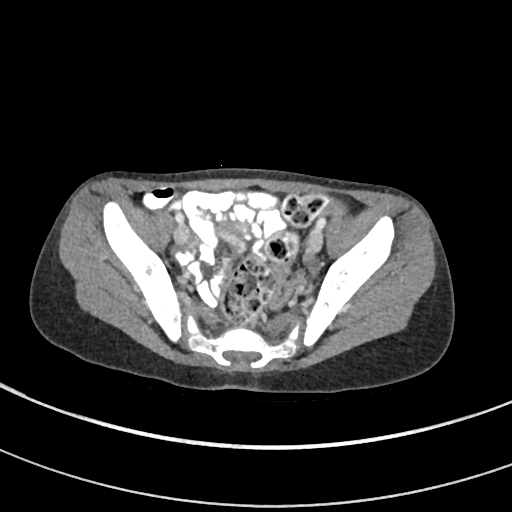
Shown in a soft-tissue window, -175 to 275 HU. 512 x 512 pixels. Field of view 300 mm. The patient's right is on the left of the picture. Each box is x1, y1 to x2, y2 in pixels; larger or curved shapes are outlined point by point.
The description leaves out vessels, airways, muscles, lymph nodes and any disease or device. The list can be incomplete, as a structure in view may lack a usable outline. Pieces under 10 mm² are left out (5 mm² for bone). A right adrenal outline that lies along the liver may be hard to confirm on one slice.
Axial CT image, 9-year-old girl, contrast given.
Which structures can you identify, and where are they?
The small intestine is at outline [189, 190, 211, 193, 253, 190, 273, 194, 279, 200, 279, 212, 288, 226, 276, 230, 263, 242, 261, 249, 267, 261, 250, 252, 234, 263, 221, 285, 216, 309, 209, 307, 198, 295, 190, 273, 176, 261, 171, 251, 172, 247, 184, 244, 191, 234, 182, 200]. Large intestine at x1=141 y1=185 x2=182 y2=212; outline [291, 193, 323, 193, 329, 195, 331, 200, 312, 223, 298, 229, 300, 242, 294, 262, 291, 264, 280, 264, 271, 261, 266, 256, 263, 246, 277, 231, 282, 229, 297, 229, 287, 222, 280, 207, 283, 197]. Rectum at outline [249, 254, 259, 257, 279, 282, 275, 292, 256, 318, 249, 325, 240, 327, 228, 322, 222, 316, 220, 299, 222, 288, 230, 272, 239, 261]. Gonad (ovary): x1=307 y1=259 x2=321 y2=273. Skeleton at outline [109, 202, 119, 206, 130, 227, 165, 266, 180, 313, 181, 334, 175, 341, 156, 320, 137, 282, 108, 242, 103, 211]; outline [189, 316, 195, 322, 198, 332, 207, 340, 215, 340, 230, 330, 243, 328, 257, 334, 271, 347, 283, 344, 297, 326, 297, 337, 293, 340, 295, 349, 287, 357, 272, 358, 261, 367, 251, 366, 253, 362, 256, 362, 262, 357, 258, 351, 225, 350, 222, 352, 222, 357, 229, 362, 229, 365, 223, 365, 218, 363, 209, 354, 191, 348, 188, 340, 192, 334, 187, 326]; outline [384, 216, 391, 220, 393, 227, 393, 238, 386, 259, 354, 292, 344, 304, 344, 309, 334, 316, 317, 339, 311, 345, 306, 345, 303, 342, 307, 320, 329, 268, 364, 238]. The outer skin contour is at outline [214, 168, 281, 170, 380, 184, 414, 198, 429, 215, 439, 236, 453, 289, 453, 331, 437, 362, 413, 378, 357, 391, 307, 395, 198, 391, 99, 367, 50, 343, 32, 319, 30, 283, 44, 241, 70, 195, 83, 182, 103, 172, 173, 173].